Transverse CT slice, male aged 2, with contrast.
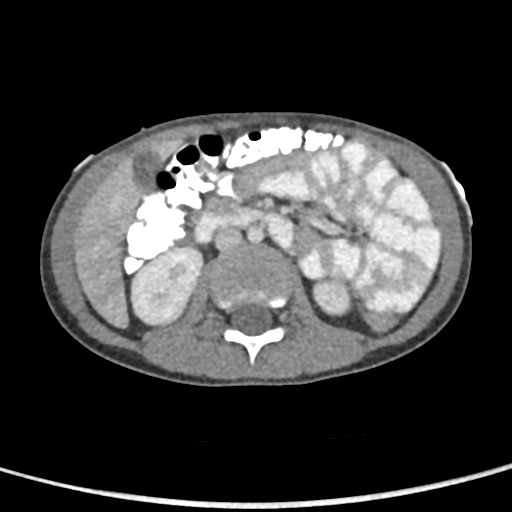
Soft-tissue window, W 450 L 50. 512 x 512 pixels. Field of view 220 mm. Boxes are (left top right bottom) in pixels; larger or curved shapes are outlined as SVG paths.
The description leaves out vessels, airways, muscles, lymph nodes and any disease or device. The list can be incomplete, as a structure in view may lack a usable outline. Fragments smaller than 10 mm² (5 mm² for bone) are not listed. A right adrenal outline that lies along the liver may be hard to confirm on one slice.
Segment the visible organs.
| Label | Position |
|---|---|
| Liver | outline M130 155L131 180L139 197L133 210V220L120 246L121 280L128 324L119 328L103 318L86 296L76 268L74 238L78 219L87 201Z; (150 139 183 159) |
| Gallbladder | outline M143 149L151 150L158 153L162 159L160 166L154 174L155 189L151 194L148 195L144 194L137 187L133 179L134 157L139 150Z |
| Duodenum | outline M253 209L279 214L289 219L293 225L294 232L292 247L283 249L278 246L270 238L268 227L259 222L251 223L246 230L235 226L221 229L206 245H201L194 239V228L198 218L204 212L213 211L240 214Z |
| Small intestine | outline M355 139L376 147L392 161L402 176L413 180L439 227L440 249L435 271L420 298L406 313L364 311L346 282L334 277L313 279L302 273L294 251L297 225L359 246L366 245L372 236L365 226L341 223L314 201L262 193L251 196L234 211L204 210L193 226L195 246L178 245L187 236V214L193 210L200 211L204 206L202 194L216 189V184L205 177L204 168L238 170L297 151L322 152L340 148Z |
| Large intestine | outline M280 126H302L336 133L343 135L346 141L329 149L296 150L268 156L238 168L202 167L204 178L215 184V188L200 194L201 209H190L186 213L185 237L131 274L125 271L122 247L136 217L137 204L140 198L151 196L156 191V173L182 145L211 130L238 137L250 130Z; outline M363 313L397 315L400 318L397 323L388 331L379 332L369 327L363 316Z |
| Right kidney | outline M179 247H191L201 255V265L195 283L182 312L173 321L162 325L147 323L139 317L133 306L134 280L148 263Z |
| Left kidney | outline M323 280L338 282L343 285L346 289L350 301L349 307L344 313L340 315L328 313L323 310L315 300L313 295V286L317 282Z |
| Skeleton | outline M277 328L283 330L281 338L277 341H271L262 345L253 358L252 362L250 360V354L248 349L242 343L229 341L224 336L227 330H237L247 336H258L268 330H273Z; (270 298 284 307) |
| Outer skin contour | outline M265 111L321 113L376 126L414 142L449 168L465 194L472 233L465 291L445 325L416 349L387 363L356 373L293 385L201 386L169 381L114 363L76 340L52 312L40 272L44 227L73 170L92 154L161 122L213 113Z |